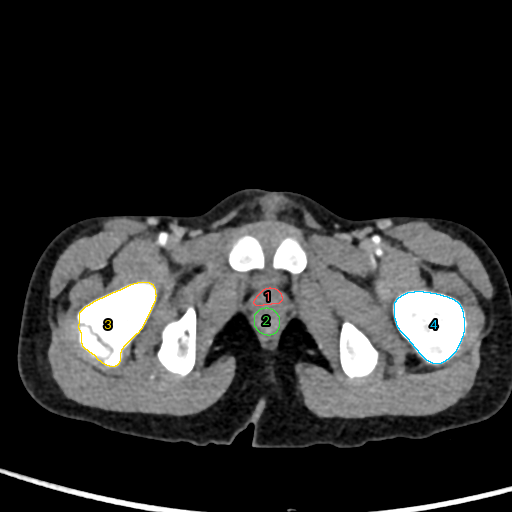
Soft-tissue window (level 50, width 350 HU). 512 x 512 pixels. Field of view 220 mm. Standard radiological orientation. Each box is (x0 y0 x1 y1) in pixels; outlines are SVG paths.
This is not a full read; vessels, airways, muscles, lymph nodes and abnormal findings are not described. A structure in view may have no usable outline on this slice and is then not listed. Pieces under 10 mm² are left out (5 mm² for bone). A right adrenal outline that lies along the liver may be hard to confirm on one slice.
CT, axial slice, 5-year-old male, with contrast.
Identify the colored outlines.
1: prostate
2: rectum
3: right proximal femur
4: left proximal femur
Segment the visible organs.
Urinary bladder: (252 272 280 287)
Rectum: (254 307 279 335)
Prostate: (253 287 282 305)
Right proximal femur: outline M137 282L153 284L155 301L142 328L121 350L119 363L115 366L106 365L82 346L78 328L79 312L93 301Z
Left proximal femur: outline M414 291L447 296L457 301L462 308L463 336L456 351L441 363L426 360L396 325L394 302L401 295Z
Other bones: (158 308 196 375); (229 236 263 271); (273 238 306 273); (340 322 377 377)
Skin surface: outline M250 189L300 194L351 218L430 217L455 222L474 232L510 275V402L482 421L428 437L356 447L270 449L243 439L219 445H191L125 435L55 414L32 397L18 368L20 321L34 268L57 235L77 222L101 216L195 214L234 193Z